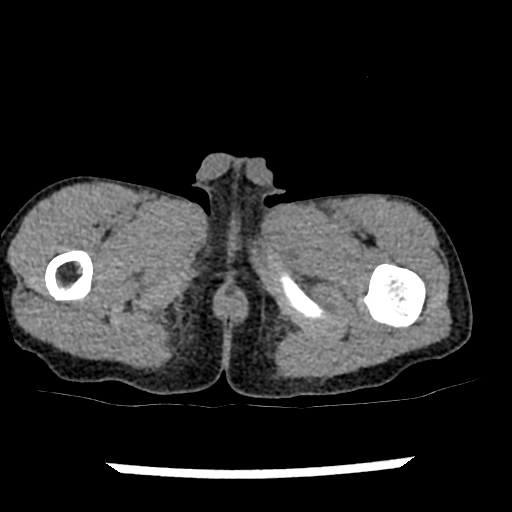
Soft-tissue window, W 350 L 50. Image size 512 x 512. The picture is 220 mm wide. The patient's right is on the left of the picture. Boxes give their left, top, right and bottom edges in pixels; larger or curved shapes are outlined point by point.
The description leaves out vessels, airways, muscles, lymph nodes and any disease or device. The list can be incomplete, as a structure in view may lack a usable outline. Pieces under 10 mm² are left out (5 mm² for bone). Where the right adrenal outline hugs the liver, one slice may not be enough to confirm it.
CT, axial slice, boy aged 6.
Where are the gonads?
At left=198, top=153, right=229, bottom=180; left=246, top=160, right=271, bottom=184.
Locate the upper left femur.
Outline (379, 264) (391, 264) (407, 268) (423, 281) (425, 285) (423, 306) (412, 324) (397, 327) (379, 323) (369, 313) (363, 298) (368, 292) (370, 277).
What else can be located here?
- Remaining bones: left=45, top=250, right=92, bottom=300; outline (284, 276) (288, 277) (318, 307) (321, 311) (318, 316) (307, 316) (292, 305) (284, 289) (282, 281) (282, 278)
- Body surface (skin): outline (219, 150) (249, 156) (265, 164) (277, 190) (266, 198) (268, 206) (301, 198) (375, 192) (403, 196) (426, 208) (445, 229) (463, 269) (471, 300) (471, 327) (466, 339) (449, 354) (415, 365) (377, 387) (343, 395) (295, 399) (258, 399) (224, 385) (185, 395) (154, 395) (118, 383) (76, 383) (59, 377) (27, 351) (18, 342) (1, 306) (4, 302) (0, 271) (1, 226) (47, 186) (78, 176) (111, 178) (172, 192) (207, 212) (210, 201) (208, 194) (197, 185) (198, 167) (206, 154)